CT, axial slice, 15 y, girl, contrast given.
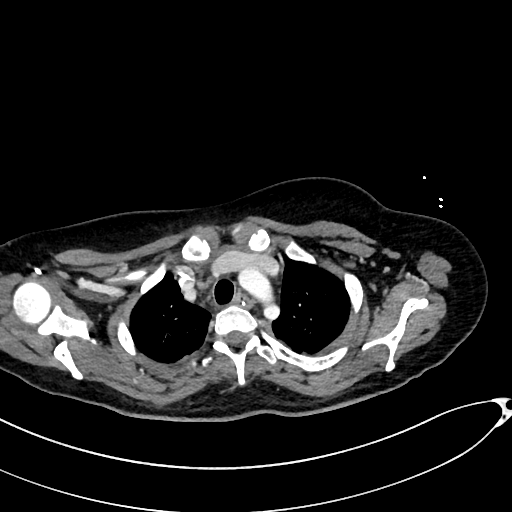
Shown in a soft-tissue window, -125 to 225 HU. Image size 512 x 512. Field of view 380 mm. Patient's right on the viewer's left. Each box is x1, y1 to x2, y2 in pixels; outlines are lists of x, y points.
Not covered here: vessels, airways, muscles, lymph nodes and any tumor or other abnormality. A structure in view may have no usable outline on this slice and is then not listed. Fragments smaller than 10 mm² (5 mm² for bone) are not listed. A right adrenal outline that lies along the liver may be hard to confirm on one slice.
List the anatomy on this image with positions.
Right lung: outline [167, 275, 177, 283, 185, 301, 204, 309, 210, 317, 203, 341, 196, 349, 173, 361, 160, 361, 138, 348, 130, 331, 130, 317, 138, 301]. Spinal canal: outline [232, 330, 239, 330, 244, 333, 246, 337, 246, 343, 243, 347, 232, 348, 226, 344, 225, 336, 228, 332]. Esophagus: outline [238, 291, 244, 292, 254, 302, 255, 305, 253, 308, 244, 309, 233, 303]. Left lung at outline [290, 260, 310, 264, 329, 273, 340, 281, 349, 299, 349, 311, 341, 331, 313, 352, 294, 350, 285, 340, 277, 337, 272, 328, 272, 323, 280, 315, 284, 269]. The skeleton is at outline [27, 283, 35, 283, 41, 286, 49, 296, 49, 308, 46, 314, 37, 322, 23, 320, 16, 313, 14, 308, 14, 296, 17, 290]; outline [56, 306, 58, 306, 65, 315, 85, 322, 89, 338, 85, 339, 78, 335, 65, 336, 55, 332, 49, 334, 41, 334, 38, 331, 39, 327, 49, 317]; outline [63, 341, 66, 342, 67, 349, 70, 353, 74, 365, 82, 375, 79, 379, 74, 377, 70, 370, 57, 359, 53, 353, 55, 348]; outline [121, 323, 125, 325, 131, 337, 134, 349, 133, 354, 126, 351, 118, 339, 118, 330]; outline [162, 265, 165, 271, 162, 278, 143, 293, 141, 291, 142, 284]; outline [192, 236, 197, 237, 201, 241, 205, 240, 207, 243, 210, 250, 208, 256, 205, 259, 188, 260, 182, 255, 183, 247]; outline [263, 333, 296, 354, 307, 357, 320, 358, 344, 347, 346, 351, 341, 358, 332, 365, 323, 369, 311, 371, 278, 357, 276, 357, 275, 361, 272, 363, 260, 355, 257, 351, 257, 347, 254, 346, 245, 354, 243, 372, 244, 382, 241, 384, 238, 381, 236, 365, 233, 360, 227, 354, 215, 349, 213, 345, 216, 341, 221, 341, 232, 353, 240, 354, 245, 350, 245, 346, 252, 336, 255, 335, 259, 339, 259, 344, 261, 346, 267, 346, 270, 349, 271, 346, 263, 336]; outline [231, 306, 235, 306, 238, 308, 242, 315, 244, 315, 245, 313, 249, 314, 255, 320, 256, 325, 249, 331, 245, 332, 238, 329, 232, 329, 224, 334, 219, 334, 215, 328, 216, 316, 220, 312]; outline [260, 229, 264, 230, 268, 235, 269, 243, 266, 248, 258, 251, 252, 249, 248, 243, 252, 235, 256, 234]; outline [292, 242, 304, 252, 310, 255, 314, 259, 314, 262, 313, 263, 303, 259, 295, 259, 290, 257, 286, 252, 286, 249]; outline [346, 274, 355, 277, 361, 286, 362, 298, 361, 304, 357, 311, 354, 308, 354, 305, 345, 285, 344, 277]; outline [410, 298, 425, 298, 428, 304, 424, 308, 415, 309, 407, 317, 404, 332, 397, 343, 393, 355, 394, 366, 388, 371, 385, 368, 390, 356, 390, 349, 385, 343, 376, 343, 365, 349, 362, 348, 366, 343, 382, 338, 394, 329, 399, 321, 403, 305]. The outer skin contour is at outline [308, 177, 350, 182, 393, 210, 430, 216, 450, 224, 471, 243, 485, 271, 485, 305, 471, 332, 441, 363, 393, 391, 339, 409, 301, 417, 261, 413, 228, 421, 129, 417, 97, 405, 47, 393, 0, 369, 2, 243, 32, 232, 123, 212, 212, 206, 279, 182].